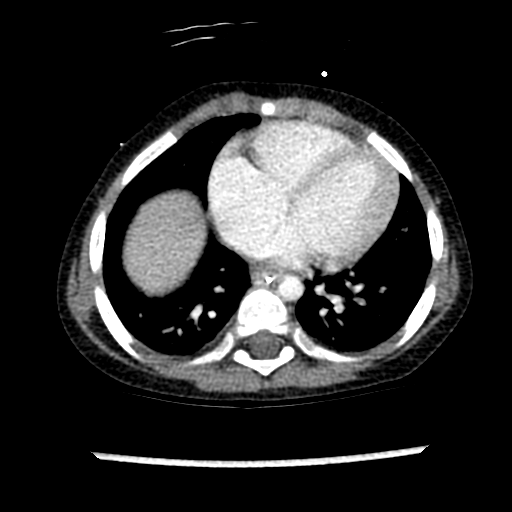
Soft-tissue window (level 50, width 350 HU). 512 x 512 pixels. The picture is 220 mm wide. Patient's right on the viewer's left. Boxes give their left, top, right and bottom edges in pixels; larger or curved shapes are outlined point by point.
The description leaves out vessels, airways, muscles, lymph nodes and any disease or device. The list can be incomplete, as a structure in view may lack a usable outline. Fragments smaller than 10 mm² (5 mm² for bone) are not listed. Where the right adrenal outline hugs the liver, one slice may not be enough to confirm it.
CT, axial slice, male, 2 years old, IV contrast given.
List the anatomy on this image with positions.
The right lung is at outline (238, 114) (252, 114) (257, 120) (236, 130) (217, 151) (203, 192) (175, 184) (145, 197) (125, 225) (118, 257) (129, 285) (150, 302) (169, 298) (184, 288) (192, 280) (212, 240) (244, 263) (247, 283) (235, 309) (210, 339) (189, 348) (151, 344) (125, 324) (108, 294) (104, 279) (108, 219) (126, 187) (187, 133) (214, 118) with a hole (202, 299) (207, 309) (216, 311) (214, 319) (203, 314) (196, 326) (191, 323) (183, 326) (184, 333) (180, 338) (162, 331). Liver: outline (170, 191) (188, 192) (194, 197) (203, 218) (205, 236) (199, 255) (183, 280) (161, 295) (150, 295) (133, 281) (124, 265) (125, 242) (142, 206). Heart at outline (283, 120) (308, 120) (342, 130) (370, 146) (395, 173) (398, 196) (387, 225) (363, 253) (345, 265) (297, 270) (259, 263) (231, 249) (212, 223) (207, 187) (212, 167) (224, 146) (247, 128). The spinal canal is at left=250, top=333, right=276, bottom=356. The esophagus is at left=262, top=270, right=281, bottom=288. The left lung is at left=296, top=294, right=324, bottom=331; left=343, top=315, right=352, bottom=326; outline (403, 180) (411, 187) (425, 219) (429, 266) (419, 296) (403, 321) (387, 336) (362, 345) (356, 341) (356, 331) (360, 327) (352, 308) (370, 306) (364, 292) (371, 282) (359, 279) (356, 267) (386, 234) (400, 202) with a hole (381, 283) (392, 287) (378, 297) (375, 289). Bones: left=89, top=213, right=104, bottom=271; outline (96, 288) (99, 288) (103, 292) (113, 311) (130, 336) (131, 341) (128, 343) (128, 345) (136, 354) (136, 356) (127, 351) (117, 341) (108, 329) (96, 303); outline (168, 132) (171, 133) (176, 140) (142, 167) (126, 183) (122, 183) (124, 174) (133, 161) (143, 151); outline (229, 334) (232, 337) (231, 346) (221, 357) (218, 359) (212, 359) (198, 363) (193, 362) (212, 352) (221, 351) (228, 344) (227, 337); outline (287, 346) (293, 350) (292, 357) (278, 365) (265, 375) (252, 367) (240, 363) (234, 358) (235, 353) (239, 350) (242, 350) (252, 360) (273, 360) (278, 358) (280, 356) (281, 351); left=237, top=289, right=287, bottom=335; left=262, top=104, right=273, bottom=113; outline (297, 329) (299, 330) (299, 340) (306, 349) (311, 351) (315, 347) (318, 347) (337, 354) (339, 356) (351, 359) (335, 361) (332, 359) (328, 359) (324, 356) (317, 356) (307, 353) (296, 342) (294, 334); outline (371, 133) (374, 133) (396, 151) (406, 164) (411, 178) (408, 178) (393, 166) (368, 141) (368, 136); outline (430, 285) (433, 285) (435, 291) (434, 298) (429, 311) (418, 328) (406, 340) (399, 344) (406, 332) (405, 328) (410, 315) (426, 289); left=428, top=210, right=443, bottom=259. Skin surface at outline (242, 80) (313, 84) (365, 100) (396, 120) (423, 148) (443, 178) (467, 242) (472, 268) (471, 294) (463, 315) (450, 334) (408, 375) (380, 385) (304, 399) (187, 399) (145, 391) (116, 381) (91, 364) (66, 333) (57, 305) (57, 277) (62, 252) (82, 203) (110, 158) (150, 118) (180, 96) (207, 84).